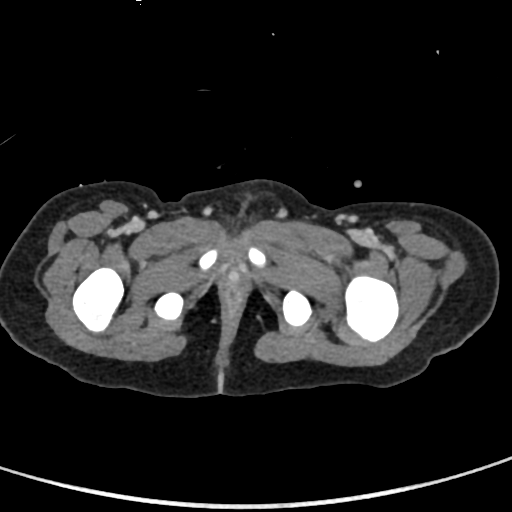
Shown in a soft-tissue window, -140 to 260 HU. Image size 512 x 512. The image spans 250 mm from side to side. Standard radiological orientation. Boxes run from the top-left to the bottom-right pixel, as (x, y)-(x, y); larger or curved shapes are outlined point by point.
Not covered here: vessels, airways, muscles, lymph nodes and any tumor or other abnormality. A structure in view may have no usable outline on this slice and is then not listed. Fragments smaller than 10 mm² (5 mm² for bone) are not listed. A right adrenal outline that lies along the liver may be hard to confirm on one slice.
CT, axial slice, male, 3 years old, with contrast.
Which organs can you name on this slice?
Right proximal femur and left proximal femur.
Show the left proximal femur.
Outline (357, 276) (368, 276) (386, 282) (393, 288) (396, 295) (398, 316) (388, 333) (376, 340) (369, 340) (360, 336) (347, 323) (345, 292) (349, 282).
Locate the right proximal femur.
At (72, 267)-(123, 331).
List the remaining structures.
Other bones: (155, 293)-(182, 319); (200, 251)-(215, 268); (249, 248)-(264, 265); (284, 291)-(310, 325)
Skin surface: outline (112, 180) (139, 184) (172, 200) (222, 182) (271, 180) (296, 190) (322, 207) (358, 202) (423, 202) (441, 206) (474, 222) (491, 241) (499, 265) (495, 305) (484, 324) (466, 341) (438, 357) (417, 375) (386, 387) (334, 384) (263, 395) (163, 397) (93, 385) (26, 351) (1, 332) (0, 265) (1, 256) (45, 202) (76, 186)